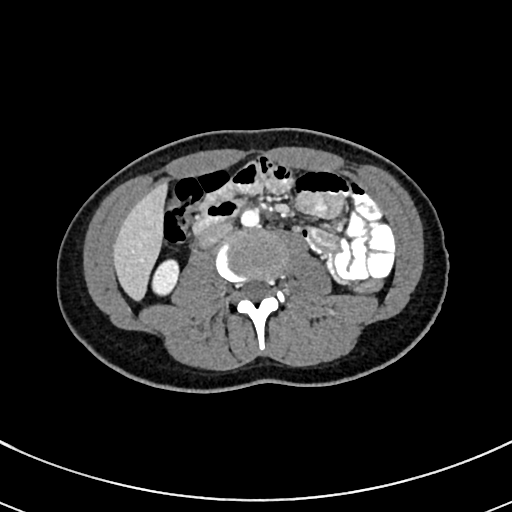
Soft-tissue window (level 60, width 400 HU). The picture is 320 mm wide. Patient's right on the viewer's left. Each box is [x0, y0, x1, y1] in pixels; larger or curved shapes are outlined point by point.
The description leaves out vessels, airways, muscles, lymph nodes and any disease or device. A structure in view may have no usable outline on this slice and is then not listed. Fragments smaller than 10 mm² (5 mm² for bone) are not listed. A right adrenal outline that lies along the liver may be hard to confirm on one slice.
Transverse CT slice, 16-year-old girl, with contrast.
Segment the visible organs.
| Organ or tissue | Where |
|---|---|
| Liver | outline 164,182 167,182 167,189 163,204 161,246 151,269 145,294 137,301 124,290 118,279 114,264 114,245 132,209 148,193 |
| Right kidney | [151, 259, 179, 297] |
| Large intestine | outline 217,170 226,170 230,176 229,180 218,189 208,191 203,195 198,209 191,213 193,219 187,230 185,242 182,244 168,243 164,238 164,210 172,194 175,182 180,178 198,176; [353, 278, 384, 295] |
| Duodenum | outline 236,198 240,198 245,202 237,215 230,219 219,221 210,225 197,237 193,234 193,225 200,218 203,210 206,207 221,200 |
| Small intestine | outline 260,154 295,168 334,172 362,187 383,213 393,234 395,253 390,272 384,277 368,277 340,284 326,266 328,255 315,253 304,238 301,232 304,225 342,237 354,206 350,196 344,200 340,215 334,219 323,219 295,209 291,190 276,195 265,188 256,195 218,199 198,212 208,192 219,190 |
| Spinal canal | [242, 280, 269, 301] |
| Skeleton | outline 226,244 228,246 226,251 227,267 235,275 245,278 242,281 232,282 227,280 221,276 217,270 216,259 218,253 220,249; outline 267,297 275,298 277,300 278,306 276,309 271,311 265,319 264,347 263,349 260,349 256,328 252,319 247,313 239,312 237,309 237,305 240,301 246,299 250,301 257,309 260,306 262,300; [277, 291, 284, 301] |
| Outer skin contour | outline 265,128 301,128 349,140 391,161 420,188 439,218 449,259 447,288 435,320 419,341 394,362 362,377 333,385 301,387 262,383 229,391 190,393 146,385 115,371 77,339 60,310 56,266 60,245 70,222 109,178 160,146 203,132 |